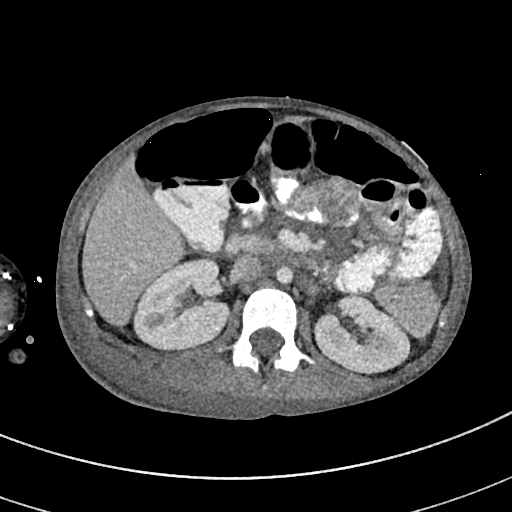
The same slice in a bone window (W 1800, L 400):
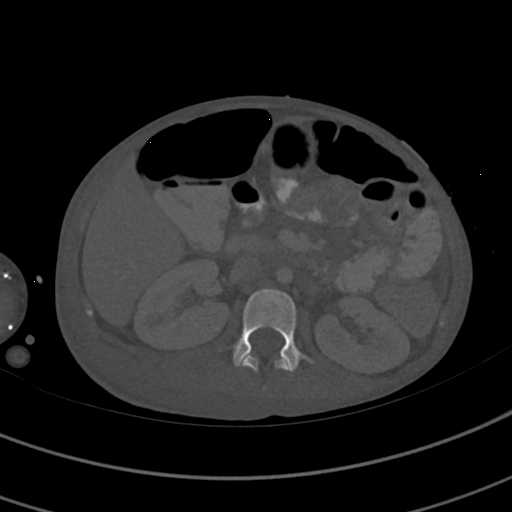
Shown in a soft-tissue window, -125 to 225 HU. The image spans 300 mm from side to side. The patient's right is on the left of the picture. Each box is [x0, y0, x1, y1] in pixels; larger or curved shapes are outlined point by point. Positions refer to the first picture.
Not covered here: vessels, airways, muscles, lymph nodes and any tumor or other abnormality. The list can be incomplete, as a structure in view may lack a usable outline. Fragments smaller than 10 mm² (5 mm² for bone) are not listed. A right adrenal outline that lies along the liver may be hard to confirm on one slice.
Axial CT, 10 y, female, with contrast.
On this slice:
[{"structure": "liver", "location": ["outline 130,156 134,157 135,173 144,189 181,234 184,250 177,261 140,292 133,302 128,321 123,325 113,325 101,316 86,292 84,244 102,192"]},
{"structure": "right kidney", "location": ["outline 196,259 214,261 219,267 218,273 210,281 191,284 183,293 178,310 181,313 214,302 224,303 229,307 224,326 213,339 201,345 175,350 149,345 134,329 140,299 161,275"]},
{"structure": "large intestine", "location": ["outline 240,107 270,110 273,124 253,167 226,183 230,210 221,248 213,254 188,254 183,232 151,196 138,174 137,149 152,133 169,124", "outline 308,117 339,120 367,132 405,160 418,174 419,180 412,184 402,184 376,178 356,184 342,177 320,173 313,164 312,140 300,121", "outline 427,279 440,298 440,307 428,334 421,339 417,339 378,304 375,299 375,290 381,280 409,284"]},
{"structure": "duodenum", "location": ["outline 234,233 259,233 267,237 277,246 286,250 306,256 329,259 336,265 335,275 329,283 325,283 320,274 314,269 308,270 280,259 264,255 230,255 226,251 224,243 226,238"]},
{"structure": "small intestine", "location": ["outline 241,177 247,178 253,186 261,190 267,202 268,212 265,223 256,230 242,230 238,225 238,213 232,202 228,183", "outline 271,167 283,174 295,174 299,181 306,180 311,185 339,178 358,187 374,180 412,186 424,178 441,223 442,250 439,258 417,281 380,278 368,295 342,293 332,285 338,265 366,244 356,231 346,227 312,223 286,215 270,184"]},
{"structure": "spinal canal", "location": ["outline 262,328 270,328 276,331 283,338 283,343 280,348 272,354 260,353 253,347 250,341 249,338 251,334"]},
{"structure": "stomach", "location": ["outline 284,121 293,122 301,127 307,134 312,147 312,156 309,163 304,168 294,172 277,170 272,165 268,156 270,137 274,129"]},
{"structure": "left kidney", "location": ["outline 353,295 364,297 378,310 387,314 406,335 410,348 401,363 385,371 361,373 339,365 320,350 314,337 314,326 317,320 325,315 334,315 359,345 367,341 365,333 337,305 342,298"]},
{"structure": "skeleton", "location": ["[87, 310, 91, 315]", "outline 266,288 285,293 290,297 295,307 293,342 296,348 311,361 301,357 292,371 276,367 275,362 281,358 280,350 285,340 278,331 269,325 254,330 248,338 251,345 249,353 257,360 257,370 234,363 234,346 242,334 244,308 253,293", "[440, 321, 444, 326]"]},
{"structure": "outer skin contour", "location": ["[1, 256, 26, 362]", "outline 270,97 308,100 344,112 383,130 420,157 448,196 469,247 471,285 457,333 439,360 404,387 373,401 324,413 231,421 163,413 128,403 101,386 82,368 60,329 56,311 56,265 60,233 70,201 98,161 140,130 194,106"]}]